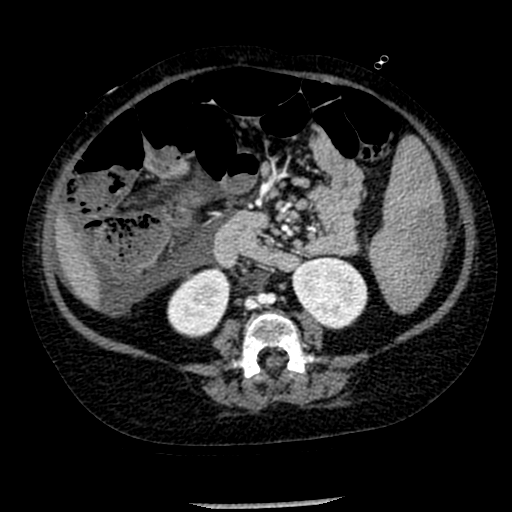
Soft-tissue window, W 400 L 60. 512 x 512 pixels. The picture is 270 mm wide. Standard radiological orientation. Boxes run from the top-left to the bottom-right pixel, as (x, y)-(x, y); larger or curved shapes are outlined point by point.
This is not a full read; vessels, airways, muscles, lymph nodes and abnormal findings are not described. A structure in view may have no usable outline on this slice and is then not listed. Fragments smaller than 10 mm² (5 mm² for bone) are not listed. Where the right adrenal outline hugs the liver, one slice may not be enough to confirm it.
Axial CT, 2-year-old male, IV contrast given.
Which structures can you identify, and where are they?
Liver at outline (61, 212) (63, 212) (68, 223) (82, 242) (97, 274) (100, 292) (98, 308) (89, 306) (74, 293) (60, 264) (55, 243) (55, 225). Large intestine at outline (179, 78) (189, 81) (191, 96) (186, 125) (195, 154) (186, 160) (188, 173) (179, 178) (165, 178) (142, 168) (130, 191) (112, 208) (117, 211) (152, 208) (164, 202) (182, 184) (196, 180) (211, 185) (217, 196) (212, 203) (198, 210) (188, 232) (170, 231) (165, 249) (153, 267) (131, 272) (96, 256) (94, 240) (67, 201) (65, 187) (80, 152) (102, 126) (129, 105); outline (348, 86) (372, 94) (402, 118) (403, 127) (397, 143) (383, 159) (369, 162) (358, 159) (361, 141) (353, 125) (345, 116) (341, 101) (341, 93). The right kidney is at outline (208, 268) (220, 270) (227, 278) (229, 285) (227, 305) (213, 330) (200, 337) (185, 337) (176, 332) (170, 325) (167, 315) (168, 303) (180, 286) (197, 273). The small intestine is at outline (233, 66) (259, 67) (340, 87) (340, 109) (359, 141) (356, 162) (363, 172) (361, 201) (354, 209) (360, 242) (357, 255) (314, 256) (290, 272) (242, 255) (229, 268) (217, 263) (213, 249) (215, 233) (244, 209) (270, 214) (270, 226) (260, 235) (261, 241) (270, 247) (295, 252) (310, 241) (321, 239) (323, 230) (308, 192) (320, 184) (332, 186) (330, 174) (313, 158) (311, 116) (303, 132) (291, 139) (267, 135) (245, 119) (230, 117) (238, 147) (260, 155) (258, 179) (247, 193) (228, 193) (220, 182) (203, 171) (197, 161) (194, 136) (188, 126) (188, 113) (193, 102) (190, 80) (209, 70). Left kidney at outline (328, 257) (339, 258) (350, 264) (360, 274) (367, 289) (366, 302) (361, 312) (350, 324) (340, 329) (328, 327) (319, 321) (300, 301) (293, 286) (294, 272) (302, 264) (313, 259). Spleen: outline (408, 134) (416, 136) (424, 144) (434, 164) (443, 201) (446, 237) (443, 258) (432, 287) (412, 311) (401, 314) (391, 308) (376, 280) (369, 249) (373, 237) (384, 225) (382, 205) (397, 146). Bones at outline (264, 314) (281, 316) (287, 319) (293, 326) (301, 354) (305, 358) (309, 356) (312, 358) (311, 360) (305, 361) (302, 372) (288, 369) (289, 355) (283, 347) (279, 345) (265, 345) (256, 355) (256, 363) (260, 370) (249, 377) (245, 376) (244, 368) (240, 365) (240, 362) (244, 357) (244, 342) (248, 328) (254, 320). Skin surface: outline (223, 45) (248, 45) (287, 54) (330, 56) (379, 73) (421, 105) (444, 128) (481, 183) (491, 211) (497, 246) (497, 278) (489, 320) (475, 354) (456, 380) (430, 404) (402, 421) (370, 431) (272, 445) (180, 447) (149, 443) (112, 429) (86, 409) (65, 384) (38, 337) (24, 290) (22, 243) (30, 204) (56, 152) (77, 124) (114, 87) (176, 54).